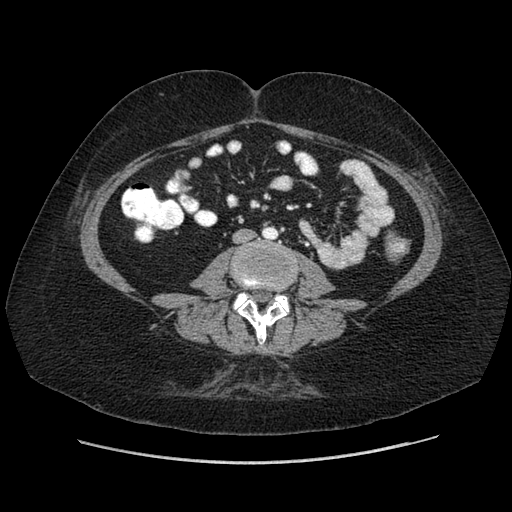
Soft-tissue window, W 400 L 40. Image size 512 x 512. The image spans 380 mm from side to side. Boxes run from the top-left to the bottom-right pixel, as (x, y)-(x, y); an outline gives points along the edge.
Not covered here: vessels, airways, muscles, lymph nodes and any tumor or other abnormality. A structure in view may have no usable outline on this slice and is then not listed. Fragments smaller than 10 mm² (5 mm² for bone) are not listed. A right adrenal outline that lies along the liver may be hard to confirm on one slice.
Axial CT image, 13-year-old girl, with intravenous and oral contrast.
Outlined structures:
[{"structure": "small bowel", "location": ["outline (194, 157) (200, 157) (201, 162) (189, 173) (189, 192) (198, 200) (199, 207) (202, 210) (210, 210) (216, 214) (217, 221) (210, 227) (204, 227) (198, 224) (195, 221) (194, 215) (185, 210) (179, 203) (178, 197) (176, 195) (169, 194) (165, 189) (167, 181) (174, 175) (175, 170) (178, 168) (185, 168) (188, 164) (188, 161)", "(206, 143)-(223, 157)", "(225, 139)-(242, 153)", "(271, 175)-(292, 191)", "(275, 139)-(291, 154)", "(293, 151)-(318, 175)", "outline (347, 159) (361, 160) (370, 167) (378, 182) (388, 193) (388, 202) (395, 211) (395, 218) (392, 223) (382, 227) (378, 235) (369, 240) (365, 257) (361, 261) (343, 269) (334, 269) (319, 260) (316, 250) (300, 231) (299, 220) (306, 219) (319, 238) (334, 246) (343, 236) (356, 228) (355, 220) (359, 213) (354, 211) (354, 206) (362, 194) (350, 177) (343, 175) (335, 179) (337, 166)"]},
{"structure": "large bowel", "location": ["(121, 181)-(183, 244)", "(382, 225)-(412, 263)"]},
{"structure": "bone", "location": ["outline (240, 294) (245, 294) (246, 300) (251, 300) (255, 304) (256, 310) (261, 316) (263, 316) (267, 312) (268, 308) (277, 300) (277, 296) (284, 296) (286, 298) (288, 307) (286, 314) (278, 318) (271, 324) (267, 324) (265, 326) (265, 338) (263, 340) (257, 336) (256, 329) (250, 321) (240, 314) (234, 307) (234, 304)", "(244, 280)-(257, 285)"]},
{"structure": "body surface (skin)", "location": ["outline (190, 70) (226, 72) (256, 87) (296, 72) (338, 74) (380, 90) (418, 122) (471, 190) (511, 270) (509, 297) (497, 338) (481, 375) (470, 387) (406, 415) (353, 429) (243, 437) (192, 433) (110, 417) (34, 379) (14, 338) (7, 299) (18, 258) (48, 194) (83, 140) (117, 102) (153, 80)"]}]